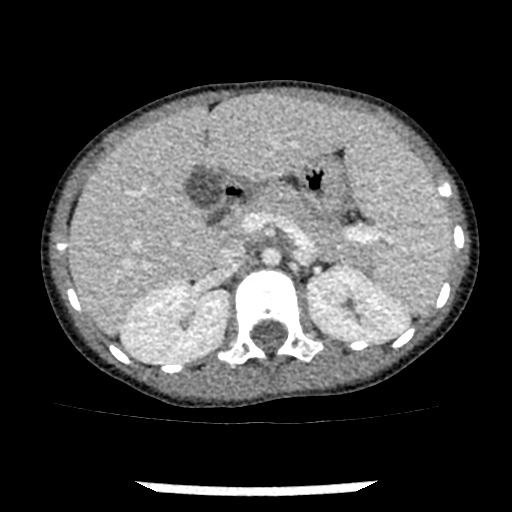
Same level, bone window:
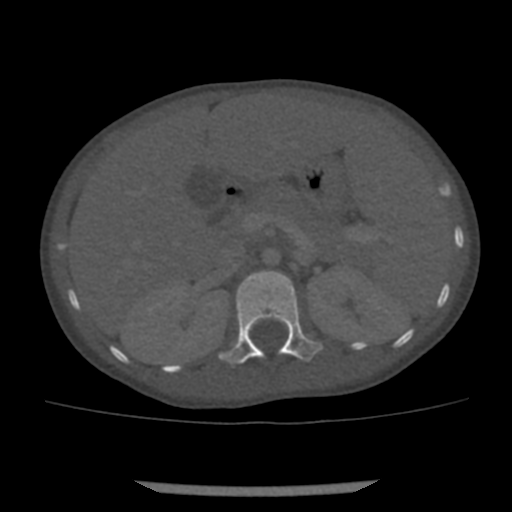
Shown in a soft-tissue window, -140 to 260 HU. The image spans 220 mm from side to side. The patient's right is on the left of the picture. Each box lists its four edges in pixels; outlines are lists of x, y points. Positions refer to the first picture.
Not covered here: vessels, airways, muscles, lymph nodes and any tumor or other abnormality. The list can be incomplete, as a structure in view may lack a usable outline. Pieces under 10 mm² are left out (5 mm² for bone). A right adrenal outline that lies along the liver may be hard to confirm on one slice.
Pediatric CT, axial slice, female, 5 years old, with intravenous contrast.
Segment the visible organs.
- Liver: outline (255, 94) (279, 95) (342, 107) (365, 113) (368, 118) (339, 147) (316, 155) (278, 177) (253, 179) (233, 175) (206, 160) (193, 165) (183, 177) (182, 188) (188, 203) (201, 213) (219, 236) (219, 253) (212, 269) (199, 277) (172, 279) (154, 285) (130, 307) (116, 334) (104, 333) (86, 312) (69, 260) (71, 227) (88, 182) (111, 151) (139, 132) (197, 107) (209, 107) (230, 98)
- Right kidney: outline (182, 280) (189, 283) (196, 295) (211, 290) (227, 291) (223, 340) (213, 351) (190, 362) (147, 363) (133, 357) (119, 336) (125, 318) (152, 289)
- Gallbladder: left=185, top=163, right=222, bottom=209
- Duodenum: outline (233, 177) (249, 181) (255, 189) (255, 197) (252, 201) (247, 204) (232, 205) (229, 209) (229, 214) (219, 223) (209, 223) (206, 219) (207, 212) (214, 210) (218, 207) (222, 197) (223, 183) (227, 179)
- Pancreas: outline (280, 180) (287, 182) (294, 189) (311, 214) (324, 222) (341, 226) (342, 235) (347, 240) (375, 248) (376, 254) (368, 273) (355, 265) (326, 256) (297, 223) (265, 211) (251, 211) (243, 217) (244, 238) (239, 247) (223, 247) (222, 234) (232, 214) (232, 208) (251, 205) (264, 184)
- Spinal canal: left=250, top=319, right=286, bottom=351
- Stomach: outline (327, 154) (334, 154) (341, 160) (350, 194) (347, 214) (333, 222) (326, 221) (313, 213) (293, 185) (284, 178) (310, 160)
- Left kidney: outline (335, 265) (347, 265) (363, 272) (405, 310) (410, 321) (409, 327) (378, 344) (363, 340) (347, 341) (325, 334) (309, 315) (307, 284) (310, 279)
- Spleen: outline (369, 120) (388, 126) (419, 158) (433, 181) (449, 220) (452, 240) (449, 267) (433, 307) (423, 315) (407, 310) (381, 287) (375, 276) (384, 232) (358, 206) (346, 165) (349, 143)
- Bones: left=67, top=289, right=80, bottom=310; left=110, top=345, right=129, bottom=363; left=162, top=364, right=181, bottom=373; outline (262, 270) (279, 272) (290, 280) (297, 299) (302, 333) (311, 340) (320, 342) (323, 347) (308, 361) (294, 355) (278, 353) (287, 339) (288, 329) (283, 322) (272, 317) (258, 320) (249, 331) (250, 339) (263, 352) (264, 357) (249, 357) (244, 362) (234, 363) (232, 366) (218, 357) (220, 352) (230, 350) (237, 339) (236, 292) (250, 274); left=350, top=341, right=367, bottom=350; left=393, top=328, right=414, bottom=347; left=436, top=283, right=449, bottom=307; left=438, top=182, right=451, bottom=196; left=453, top=226, right=464, bottom=248
- Skin surface: outline (259, 80) (301, 80) (355, 90) (392, 104) (417, 122) (453, 165) (469, 195) (479, 244) (475, 280) (465, 306) (448, 331) (418, 358) (379, 383) (343, 394) (280, 399) (244, 407) (191, 409) (174, 406) (154, 399) (99, 369) (64, 332) (50, 303) (42, 274) (41, 237) (46, 211) (58, 181) (78, 152) (126, 114) (188, 88)